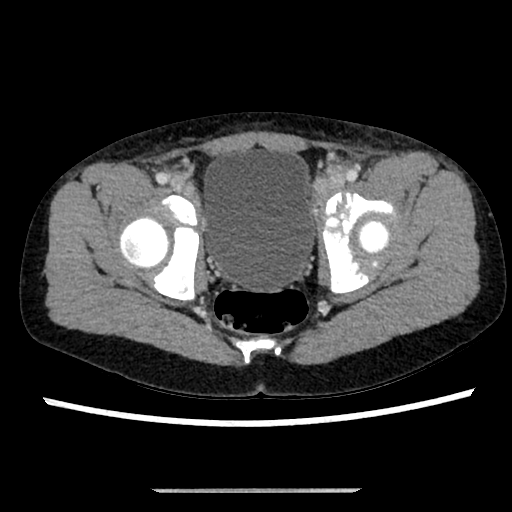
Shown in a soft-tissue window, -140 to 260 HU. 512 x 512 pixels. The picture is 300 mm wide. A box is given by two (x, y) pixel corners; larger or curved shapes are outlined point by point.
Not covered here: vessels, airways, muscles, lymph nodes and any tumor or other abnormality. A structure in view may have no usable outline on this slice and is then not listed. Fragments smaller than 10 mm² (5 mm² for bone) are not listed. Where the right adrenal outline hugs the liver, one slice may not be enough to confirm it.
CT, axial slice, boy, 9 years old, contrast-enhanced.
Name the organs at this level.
Right proximal femur, urinary bladder, rectum and left proximal femur.
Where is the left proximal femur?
Outline (369, 221) (381, 222) (385, 225) (388, 230) (389, 243) (384, 250) (377, 253) (368, 253) (364, 251) (358, 241) (358, 233) (360, 227) (364, 223); 3.0 cm².
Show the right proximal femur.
Outline (141, 218) (149, 218) (157, 222) (164, 230) (167, 240) (167, 251) (163, 258) (154, 265) (148, 267) (134, 265) (124, 257) (120, 250) (120, 235) (122, 231) (129, 223); 6.5 cm².
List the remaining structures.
- Urinary bladder: outline (246, 149) (291, 152) (301, 156) (308, 169) (307, 197) (315, 227) (314, 240) (298, 276) (278, 289) (252, 290) (235, 283) (215, 264) (207, 248) (206, 170) (222, 154); 45.8 cm²
- Rectum: outline (293, 286) (300, 287) (305, 293) (310, 313) (304, 323) (291, 331) (278, 335) (252, 336) (228, 331) (214, 322) (212, 299) (222, 289) (273, 292); 14.0 cm²
- Other bones: outline (179, 227) (191, 228) (199, 238) (193, 274) (194, 294) (190, 299) (170, 297) (159, 292) (154, 286) (154, 278) (168, 264) (172, 256) (175, 243) (174, 232); outline (171, 195) (180, 196) (191, 203) (195, 210) (196, 223) (194, 225) (190, 225) (180, 221) (174, 216) (174, 213) (168, 205) (162, 202); (237, 339)-(273, 349); outline (347, 193) (351, 195) (357, 194) (367, 200) (382, 200) (388, 203) (392, 210) (390, 213) (373, 210) (366, 211) (356, 219) (347, 234) (347, 245) (352, 261) (358, 266) (356, 272) (365, 275) (368, 280) (362, 286) (351, 291) (335, 292) (331, 288) (331, 274) (323, 232) (326, 228) (326, 221) (331, 216) (336, 218) (339, 223) (335, 227) (329, 227) (328, 230) (332, 233) (340, 232) (343, 234) (340, 215) (347, 216) (349, 214) (349, 210) (346, 207); (326, 192)-(342, 215)
- Skin surface: outline (232, 112) (293, 112) (376, 126) (415, 138) (456, 162) (484, 195) (501, 240) (508, 290) (495, 321) (444, 359) (412, 375) (366, 391) (318, 399) (262, 396) (200, 399) (173, 395) (99, 371) (39, 344) (22, 319) (19, 282) (30, 222) (47, 191) (71, 167) (117, 140) (174, 122)